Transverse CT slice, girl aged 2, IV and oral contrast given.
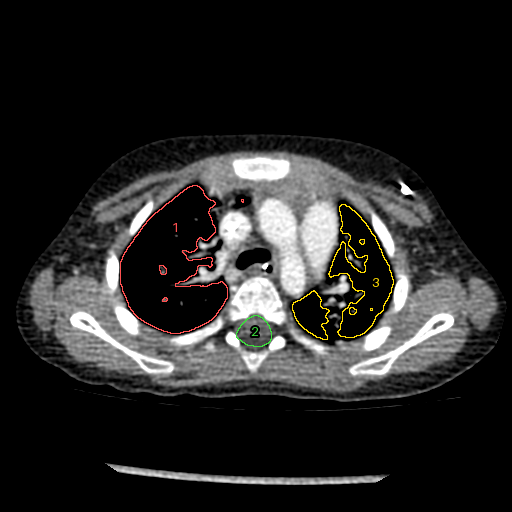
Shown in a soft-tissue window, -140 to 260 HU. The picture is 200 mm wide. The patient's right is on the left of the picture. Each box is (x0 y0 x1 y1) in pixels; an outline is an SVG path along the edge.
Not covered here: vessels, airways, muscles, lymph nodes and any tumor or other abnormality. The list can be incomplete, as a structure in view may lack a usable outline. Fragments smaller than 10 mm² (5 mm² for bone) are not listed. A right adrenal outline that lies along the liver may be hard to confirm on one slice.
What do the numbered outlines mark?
1: right lung
2: vertebral canal
3: left lung
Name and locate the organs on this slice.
- Right lung: outline M192 185L199 186L215 202L208 212L215 232L207 240L200 237L194 251H182L189 260L211 257L212 265H199L194 275L175 285L206 286L222 281L227 287V298L208 322L189 331L170 333L144 322L130 309L120 284V261L146 221Z; area 15.5 cm²
- Vertebral canal: outline M253 315H258L262 317L269 325L271 331L270 341L262 346L247 345L236 337V332L240 325L247 318Z
- Esophagus: (260 261 277 276)
- Left lung: outline M313 290L321 299L320 305L323 308L329 310L325 316L328 321L321 325L325 330L327 339L316 337L304 329L296 320L292 310L293 302L299 300Z; outline M341 204L349 206L366 223L389 265L393 279L391 292L383 310L364 333L354 337L340 336L337 331L340 328L342 311L350 302L355 303L364 292L352 287L346 273L331 277L328 273L342 241L345 243L347 260L361 272L365 270L364 262L367 256L357 257L348 245L350 236L340 230Z; area 8.5 cm²
- Bone: outline M76 312H84L89 314L108 335L126 348L143 356L168 362L173 366V368L169 372H149L143 369L131 356L123 350L91 332L74 326L71 323L70 318Z; (106 255 118 289); (115 306 137 334); (129 202 152 233); outline M218 319L221 321V325L212 333L205 335L188 344H181L176 341V339L181 336L191 334L199 330H203L215 324Z; (226 332 239 346); outline M256 277L266 278L277 293L281 306L275 310L277 312H283L284 316L281 322L277 323L268 320L257 311L250 313L244 318L241 317L234 320L232 319L231 312L233 310H239L231 302L237 292V290L232 289V287L234 286L238 289L245 282Z; outline M256 157L269 158L273 160H286L289 163L288 171L284 176L277 179L262 178L256 180L242 178L237 175L232 163L234 160L252 159Z; (242 354 265 370); (269 336 284 349); outline M439 313H448L451 315L453 317V323L447 329L435 333L404 350L396 357L385 373H357L354 375L350 372V369L353 366L365 362L371 358L385 355L388 352L393 351L403 345L411 339L433 316Z; (365 326 389 350); (372 214 394 255); (394 276 408 310)
- Body surface (skin): outline M250 132L351 140L382 150L408 166L433 193L503 294V319L485 355L464 373L436 389L399 399L359 403L278 397L202 399L128 393L79 381L39 357L20 332L16 317L18 296L30 268L90 185L121 156L156 140L192 134Z